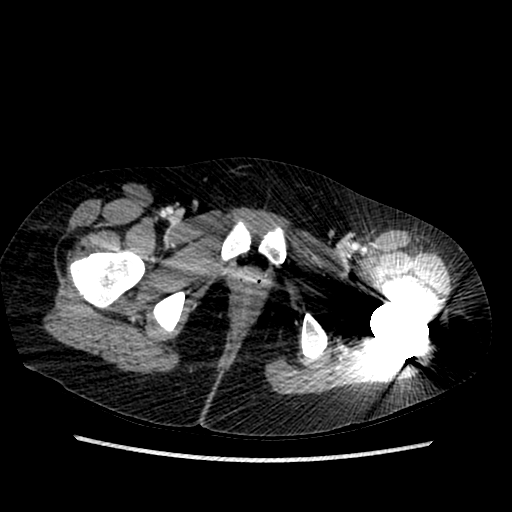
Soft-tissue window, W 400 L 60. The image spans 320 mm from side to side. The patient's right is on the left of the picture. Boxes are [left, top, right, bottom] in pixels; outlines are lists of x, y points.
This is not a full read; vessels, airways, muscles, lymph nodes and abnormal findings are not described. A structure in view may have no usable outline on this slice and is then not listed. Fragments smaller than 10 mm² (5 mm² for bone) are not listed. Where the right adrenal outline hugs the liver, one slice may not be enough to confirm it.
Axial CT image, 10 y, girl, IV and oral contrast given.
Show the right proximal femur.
Outline 94,253 131,253 142,261 144,268 141,277 135,284 103,307 93,304 83,296 76,287 71,273 71,265 74,262; 11.3 cm².
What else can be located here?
- Rectum: [239, 288, 254, 307]; 1.0 cm²
- Other bones: [153, 292, 184, 331]; [221, 222, 250, 260]; [259, 227, 286, 263]; [301, 314, 327, 361]; outline 397,294 412,296 425,308 429,331 425,346 420,353 390,366 381,363 368,349 375,339 370,327 370,318 378,307 386,302 391,302 392,296
- Skin surface: outline 231,157 276,160 312,170 368,198 415,216 449,236 467,255 479,275 491,313 491,338 487,347 476,353 462,338 449,331 439,329 435,335 448,353 473,361 472,374 441,395 376,421 317,435 270,441 195,427 168,427 126,417 83,399 30,369 20,354 1,297 0,256 1,250 34,208 62,184 91,172 137,166 178,166